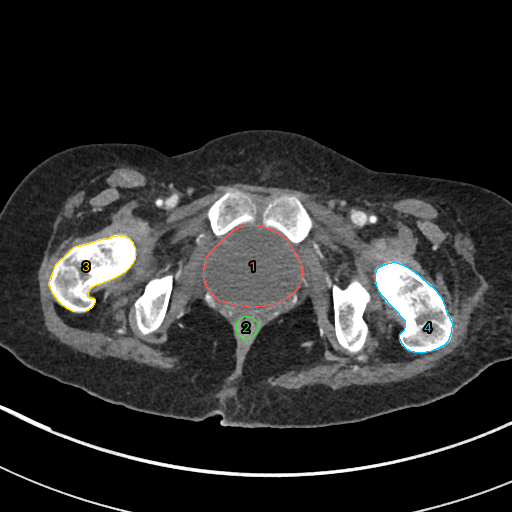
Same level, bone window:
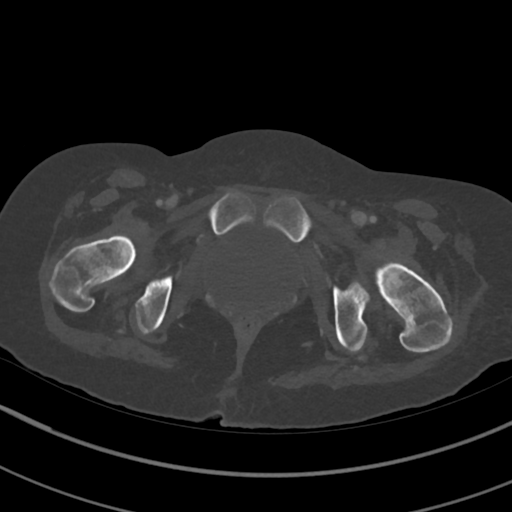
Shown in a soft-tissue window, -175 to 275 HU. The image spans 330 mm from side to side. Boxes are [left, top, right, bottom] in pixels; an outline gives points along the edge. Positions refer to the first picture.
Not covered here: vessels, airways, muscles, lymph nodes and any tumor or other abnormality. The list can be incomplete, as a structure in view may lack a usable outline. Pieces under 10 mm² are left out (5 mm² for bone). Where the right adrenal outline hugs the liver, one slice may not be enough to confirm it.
Axial CT image, 11 y, girl, contrast given.
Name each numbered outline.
1: bladder
2: rectum
3: upper right femur
4: upper left femur
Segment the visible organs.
Upper right femur: outline 117,235 127,237 133,242 135,247 133,263 125,272 89,290 88,296 95,299 91,308 85,311 72,311 66,308 57,300 48,284 55,264 75,246
Bladder: outline 243,225 262,226 280,233 299,259 302,266 299,286 282,301 255,307 235,305 218,300 206,287 203,279 206,256 232,230
Rectum: [235, 316, 258, 340]
Upper left femur: outline 391,262 402,264 414,271 441,296 452,322 449,339 444,345 431,351 414,352 406,349 401,343 399,334 404,329 405,321 380,294 375,282 376,269
Remaining bones: [135, 276, 172, 333]; [208, 192, 255, 235]; [263, 196, 311, 242]; [333, 282, 369, 351]
Body surface (skin): outline 248,130 299,134 373,170 464,182 509,199 510,360 490,366 452,395 428,405 356,423 274,429 232,427 215,420 184,421 127,409 42,375 1,349 0,211 31,171 49,157 80,145 137,144 174,155 198,148 221,136